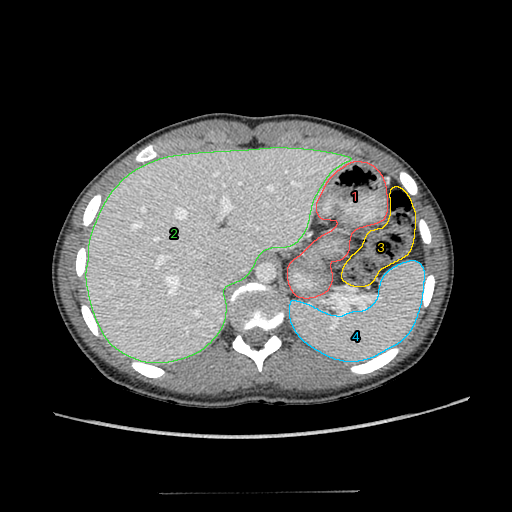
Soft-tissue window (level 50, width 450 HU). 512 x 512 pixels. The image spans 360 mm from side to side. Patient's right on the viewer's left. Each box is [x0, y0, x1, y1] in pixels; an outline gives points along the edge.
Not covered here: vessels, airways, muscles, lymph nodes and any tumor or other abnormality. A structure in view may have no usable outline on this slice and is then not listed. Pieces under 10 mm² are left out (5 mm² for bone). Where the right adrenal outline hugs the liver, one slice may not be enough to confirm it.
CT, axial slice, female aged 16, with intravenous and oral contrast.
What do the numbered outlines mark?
1: stomach
2: liver
3: large intestine
4: spleen
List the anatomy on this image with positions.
| Organ or tissue | Where |
|---|---|
| Spinal canal | [246, 328, 265, 345] |
| Liver | outline 270,147 320,150 351,159 334,169 324,181 313,200 307,227 298,241 290,246 264,250 244,278 225,287 223,325 203,349 173,361 145,362 112,346 95,319 85,278 90,235 111,191 129,173 159,158; about 173.4 cm² on this slice |
| Spleen | outline 409,260 415,260 423,267 423,292 415,322 397,344 367,359 343,361 314,349 295,332 289,318 291,300 337,316 364,310 377,298 383,275 397,264; about 35.7 cm² on this slice |
| Stomach | outline 353,161 367,162 382,175 387,194 386,215 383,220 360,227 351,234 347,254 330,264 332,281 327,291 315,297 298,297 288,284 287,267 314,240 336,225 335,220 318,216 316,202 328,179; about 32.4 cm² on this slice |
| Large intestine | outline 394,186 402,188 407,193 415,211 415,229 411,249 401,259 382,268 370,284 350,285 341,278 342,268 350,256 362,245 366,234 370,230 381,228 387,222 390,214 389,193; about 17.9 cm² on this slice |
| Skeleton | [75, 248, 86, 276]; outline 84,305 89,308 98,327 97,335 95,335 91,331 84,320 81,312 81,308; [83, 195, 100, 225]; [132, 361, 164, 378]; outline 150,145 156,153 155,157 143,162 138,161 136,159 137,155; outline 239,335 251,349 256,351 262,349 265,343 273,336 276,336 280,340 281,345 263,360 262,369 261,371 259,371 255,362 250,357 234,349 232,343; [235, 282, 264, 293]; outline 280,314 282,314 283,317 280,323 273,328 267,330 259,326 254,326 249,329 245,328 245,325 253,319 264,318 266,320 270,320 274,316; outline 392,348 397,349 397,353 391,360 380,368 363,374 359,374 352,371 352,366 365,363; outline 401,172 406,173 415,182 417,190 414,194 411,194 400,181 399,178; [419, 220, 431, 243]; [422, 275, 434, 306] |
| Outer skin contour | outline 216,113 242,116 301,114 337,122 380,142 420,177 437,202 449,230 453,279 437,332 412,367 378,387 334,401 303,405 258,401 228,407 194,407 135,393 104,376 83,353 60,314 52,284 54,249 72,205 87,184 134,143 177,122 |